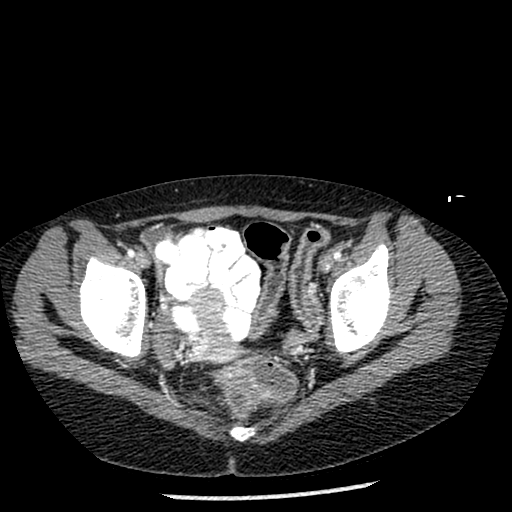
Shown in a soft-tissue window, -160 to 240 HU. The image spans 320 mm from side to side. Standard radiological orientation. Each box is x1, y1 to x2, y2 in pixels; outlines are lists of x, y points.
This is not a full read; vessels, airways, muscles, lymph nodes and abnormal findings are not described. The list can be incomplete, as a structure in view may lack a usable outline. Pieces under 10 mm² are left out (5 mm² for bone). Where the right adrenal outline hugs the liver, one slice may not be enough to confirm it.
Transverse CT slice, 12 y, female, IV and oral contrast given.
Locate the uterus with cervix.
Outline [205, 288, 214, 288, 221, 292, 224, 298, 222, 312, 223, 325, 229, 335, 248, 352, 226, 363, 212, 363, 202, 356, 202, 332, 196, 314, 188, 303, 188, 300, 196, 290].
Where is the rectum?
Outline [253, 355, 264, 355, 286, 367, 297, 378, 299, 389, 283, 407, 257, 406, 245, 420, 240, 421, 228, 408, 213, 371, 238, 359].
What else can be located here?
- Gonads: x1=152 y1=310 x2=179 y2=363; x1=309 y1=294 x2=322 y2=325
- Small bowel: outline [205, 226, 236, 231, 247, 254, 260, 269, 260, 291, 249, 331, 242, 341, 236, 340, 226, 328, 226, 298, 217, 287, 197, 288, 182, 300, 165, 285, 164, 273, 168, 264, 155, 253, 156, 243, 166, 237, 175, 240, 194, 228]; x1=171 y1=304 x2=200 y2=339
- Large bowel: outline [258, 219, 273, 222, 288, 233, 290, 250, 286, 265, 285, 291, 275, 319, 259, 339, 249, 342, 256, 309, 264, 292, 264, 279, 267, 270, 247, 248, 241, 232, 248, 223]; outline [318, 227, 327, 228, 331, 233, 331, 240, 315, 254, 305, 288, 319, 336, 312, 343, 303, 342, 297, 344, 286, 355, 282, 352, 283, 335, 286, 329, 292, 326, 299, 329, 303, 328, 297, 320, 290, 303, 290, 271, 299, 250, 299, 239, 302, 232, 308, 228]
- Bone: outline [92, 257, 102, 263, 126, 269, 140, 280, 145, 297, 145, 312, 140, 351, 135, 356, 127, 356, 103, 346, 84, 322, 81, 285]; x1=231 y1=427 x2=253 y2=440; outline [382, 244, 388, 252, 387, 305, 383, 309, 385, 316, 382, 325, 367, 343, 350, 351, 340, 351, 335, 345, 331, 323, 331, 289, 342, 274, 365, 263]
- Body surface (skin): outline [223, 174, 300, 176, 370, 190, 447, 229, 479, 254, 501, 286, 506, 300, 505, 310, 493, 349, 479, 379, 450, 417, 403, 443, 353, 462, 312, 473, 267, 478, 173, 477, 135, 471, 102, 459, 68, 429, 36, 386, 16, 345, 1, 297, 1, 244, 38, 224, 100, 198, 173, 180]